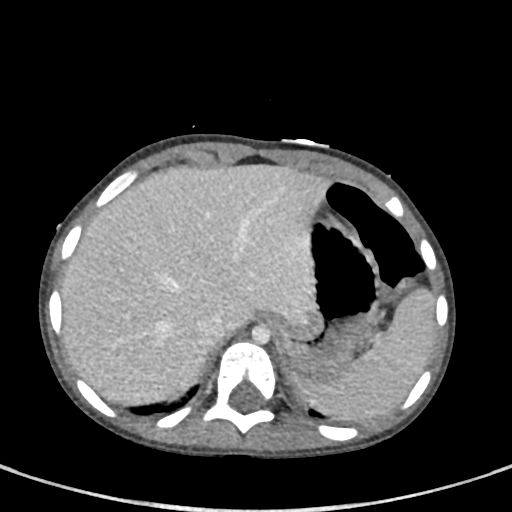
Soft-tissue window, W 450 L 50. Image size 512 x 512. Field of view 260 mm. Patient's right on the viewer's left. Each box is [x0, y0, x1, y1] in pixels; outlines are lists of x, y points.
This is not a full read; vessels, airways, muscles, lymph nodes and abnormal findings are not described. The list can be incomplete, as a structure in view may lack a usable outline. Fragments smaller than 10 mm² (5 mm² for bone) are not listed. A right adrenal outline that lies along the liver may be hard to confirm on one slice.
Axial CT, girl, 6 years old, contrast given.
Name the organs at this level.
Liver, spinal canal, stomach, spleen and large intestine.
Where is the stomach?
Outline 316,218 336,225 361,247 371,261 379,290 377,305 353,355 340,371 329,377 310,377 295,370 284,355 273,329 255,318 259,312 271,313 295,327 305,326 311,321 308,232 310,222.
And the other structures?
Liver: outline 250,165 282,167 327,181 306,229 307,321 296,325 275,311 257,310 246,323 228,333 209,350 197,378 181,395 141,406 120,406 107,401 72,366 62,330 64,280 85,231 113,201 158,173 173,169
Spinal canal: [230, 382, 259, 412]
Spleen: outline 418,288 429,290 434,299 433,340 417,379 392,410 370,419 340,420 316,410 302,399 290,379 292,372 317,381 337,377 382,338 402,300
Large intestine: outline 334,181 349,182 364,189 398,218 412,236 426,269 412,287 397,299 383,299 372,257 361,245 351,226 326,203 326,190
Skeleton: [50, 293, 60, 330]; [62, 227, 80, 257]; outline 81,381 87,385 111,410 111,415 107,415 97,409 84,397 78,387 78,383; outline 127,173 131,173 134,175 132,181 107,202 101,205 98,204 98,199 105,189 117,178; [159, 408, 188, 427]; outline 242,342 254,344 265,352 271,364 274,378 273,390 268,397 246,375 230,391 227,404 238,413 246,415 265,410 272,414 268,421 258,422 245,431 227,419 219,417 207,419 205,417 206,413 217,402 218,377 222,358 231,346; [320, 426, 355, 439]; [387, 198, 402, 215]; [405, 373, 429, 406]; [421, 242, 435, 268]; [436, 297, 447, 324]
Outer skin contour: outline 192,133 262,140 299,138 333,146 387,174 421,214 449,268 455,302 455,329 449,361 435,393 424,409 398,433 362,449 311,457 186,455 140,445 112,433 84,413 67,395 48,360 39,321 40,278 52,238 78,201 123,159 159,140